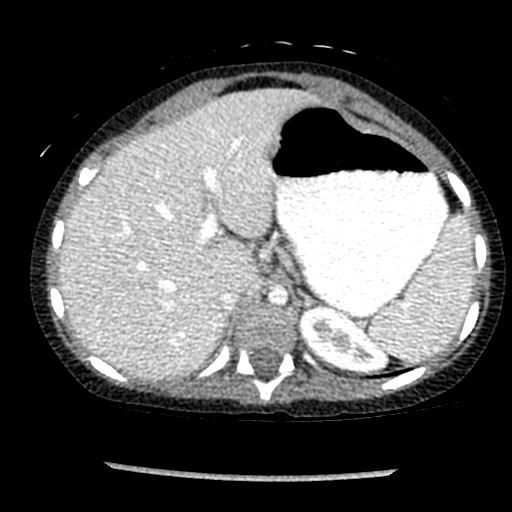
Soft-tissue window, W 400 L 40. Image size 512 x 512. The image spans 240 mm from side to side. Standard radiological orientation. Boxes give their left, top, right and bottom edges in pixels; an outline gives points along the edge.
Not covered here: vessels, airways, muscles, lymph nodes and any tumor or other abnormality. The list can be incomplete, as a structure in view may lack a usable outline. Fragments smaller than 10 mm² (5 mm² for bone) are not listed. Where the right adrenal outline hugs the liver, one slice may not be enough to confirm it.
Pediatric CT, axial slice, boy aged 4, IV and oral contrast given.
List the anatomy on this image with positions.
[{"structure": "liver", "location": ["outline (264, 89) (300, 90) (326, 102) (289, 115) (271, 141) (266, 160) (272, 183) (271, 225) (268, 231) (259, 235) (237, 233) (238, 241) (247, 246) (253, 258) (256, 278) (250, 289) (234, 304) (217, 347) (195, 369) (149, 377) (130, 374) (96, 357) (78, 339) (61, 287) (66, 230) (81, 197) (105, 164) (136, 138) (221, 96)"], "area": "99.0 cm²"},
{"structure": "spinal canal", "location": ["left=253, top=350, right=279, bottom=379"]},
{"structure": "stomach", "location": ["outline (318, 107) (332, 108) (354, 126) (387, 136) (406, 147) (429, 166) (447, 201) (441, 232) (433, 247) (406, 284) (366, 315) (354, 315) (338, 309) (314, 291) (278, 220) (276, 189) (269, 163) (274, 140) (292, 115)"], "area": "56.4 cm²"},
{"structure": "left adrenal gland", "location": ["left=297, top=288, right=318, bottom=308"]},
{"structure": "left kidney", "location": ["outline (316, 307) (325, 307) (335, 313) (341, 313) (354, 323) (385, 353) (388, 359) (386, 366) (376, 371) (355, 372) (328, 363) (317, 355) (300, 331) (302, 313)"], "area": "8.0 cm²"},
{"structure": "spleen", "location": ["outline (457, 214) (467, 220) (472, 250) (472, 280) (463, 318) (455, 336) (441, 350) (427, 359) (404, 361) (374, 341) (368, 332) (368, 324) (378, 312) (404, 296) (438, 245) (448, 221)"], "area": "18.2 cm²"},
{"structure": "bones", "location": ["left=51, top=288, right=64, bottom=317", "left=52, top=221, right=64, bottom=248", "left=79, top=168, right=97, bottom=185", "left=89, top=356, right=125, bottom=381", "left=200, top=346, right=228, bottom=376", "left=237, top=350, right=253, bottom=374", "outline (286, 354) (288, 354) (291, 357) (293, 369) (284, 376) (273, 388) (268, 399) (262, 398) (260, 396) (260, 391) (254, 381) (257, 380) (261, 383) (267, 384) (279, 377) (281, 375) (279, 367)", "left=303, top=353, right=317, bottom=367", "left=382, top=367, right=425, bottom=389", "left=448, top=173, right=469, bottom=206", "left=460, top=302, right=478, bottom=339", "left=475, top=235, right=486, bottom=268"]},
{"structure": "skin surface", "location": ["outline (294, 59) (323, 62) (351, 71) (405, 101) (441, 132) (475, 176) (495, 215) (508, 266) (503, 304) (485, 349) (467, 374) (444, 393) (407, 409) (376, 416) (312, 420) (285, 415) (190, 413) (118, 403) (94, 395) (71, 375) (52, 349) (40, 327) (31, 298) (30, 261) (34, 235) (55, 185) (88, 138) (116, 112) (146, 92) (199, 68)"]}]